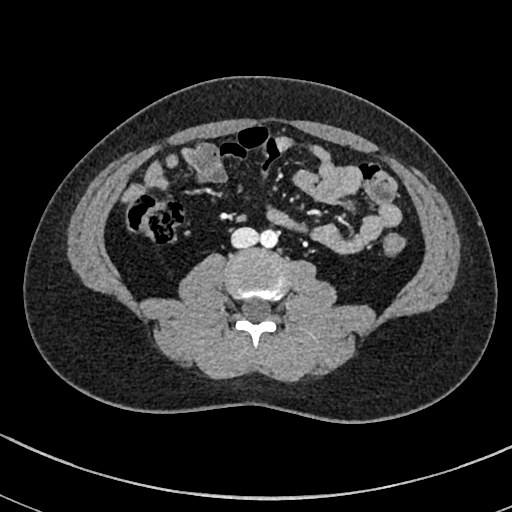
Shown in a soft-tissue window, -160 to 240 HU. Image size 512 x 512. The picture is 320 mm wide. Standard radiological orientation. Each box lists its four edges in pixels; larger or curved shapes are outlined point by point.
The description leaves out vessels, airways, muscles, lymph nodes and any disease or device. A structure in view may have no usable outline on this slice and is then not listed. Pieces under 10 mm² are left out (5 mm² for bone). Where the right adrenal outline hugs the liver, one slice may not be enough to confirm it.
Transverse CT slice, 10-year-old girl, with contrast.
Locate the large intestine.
At left=125, top=194, right=186, bottom=243; left=381, top=232, right=407, bottom=255.
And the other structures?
Small intestine: outline (157, 158) (161, 162) (164, 177) (169, 183) (167, 189) (164, 191) (155, 186) (150, 187) (138, 194) (126, 204) (122, 204) (118, 200) (127, 185) (131, 181) (143, 183) (144, 174) (148, 166) (152, 161); left=165, top=153, right=178, bottom=168; outline (254, 125) (268, 126) (272, 136) (286, 135) (296, 140) (271, 164) (265, 177) (262, 177) (259, 169) (266, 155) (261, 150) (263, 146) (259, 145) (248, 151) (247, 157) (243, 160) (230, 155) (221, 158) (228, 178) (227, 181) (196, 181) (197, 170) (184, 159) (180, 153) (180, 148) (193, 147) (200, 140) (212, 142) (218, 146) (225, 140) (235, 140) (237, 131); outline (308, 142) (327, 150) (334, 166) (355, 165) (361, 161) (378, 162) (398, 185) (392, 203) (401, 210) (401, 222) (395, 227) (384, 228) (362, 250) (344, 255) (268, 220) (265, 207) (271, 204) (310, 228) (333, 222) (343, 239) (348, 240) (360, 230) (364, 215) (378, 214) (378, 204) (361, 188) (347, 197) (357, 204) (355, 215) (339, 205) (315, 201) (291, 181) (299, 168) (318, 172) (321, 161) (306, 147)
Bones: outline (241, 320) (248, 321) (256, 325) (263, 321) (271, 321) (275, 324) (276, 328) (273, 331) (262, 332) (258, 338) (258, 343) (255, 346) (251, 334) (249, 332) (245, 330) (239, 330) (236, 328) (236, 323); left=242, top=290, right=281, bottom=299
Skin surface: outline (228, 76) (295, 78) (350, 92) (408, 125) (457, 177) (475, 206) (487, 236) (495, 268) (497, 305) (493, 329) (483, 354) (472, 371) (446, 396) (419, 411) (369, 423) (323, 421) (257, 405) (183, 413) (146, 413) (114, 407) (82, 393) (59, 376) (42, 357) (28, 328) (23, 284) (30, 244) (53, 194) (69, 172) (104, 137) (135, 113) (182, 88)